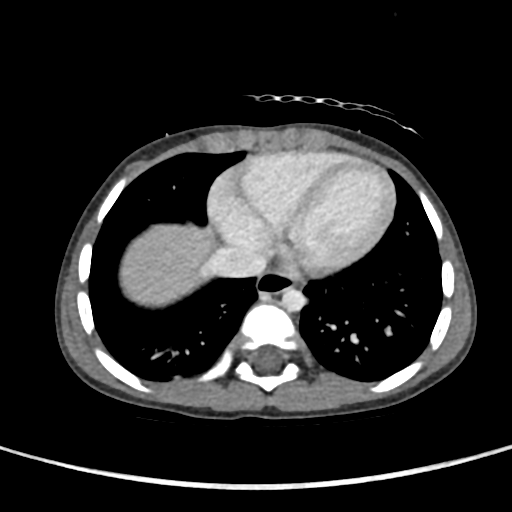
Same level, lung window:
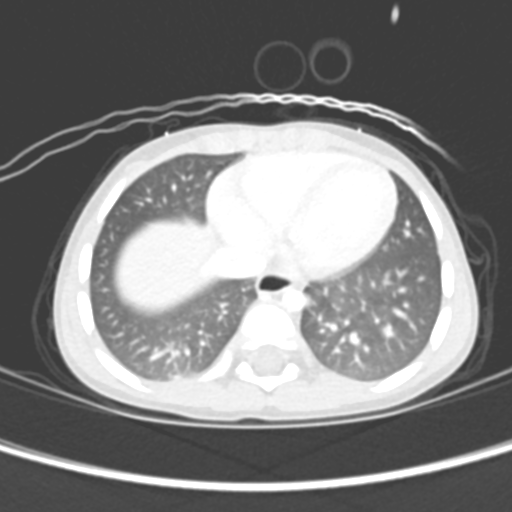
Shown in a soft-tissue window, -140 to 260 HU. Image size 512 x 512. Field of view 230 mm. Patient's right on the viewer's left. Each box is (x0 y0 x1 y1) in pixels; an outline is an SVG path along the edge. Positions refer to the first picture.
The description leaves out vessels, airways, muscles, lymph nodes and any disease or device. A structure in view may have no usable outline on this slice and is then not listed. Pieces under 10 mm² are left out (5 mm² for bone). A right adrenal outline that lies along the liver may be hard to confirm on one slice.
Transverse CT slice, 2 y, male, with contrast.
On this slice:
Right lung: outline M237 152L241 157L218 173L209 185L205 195L204 221L200 223L184 217L148 223L124 244L117 259L114 280L121 299L147 314L167 311L219 280H252L253 299L234 334L206 368L200 371L179 369L176 360L181 351L170 342L161 350L156 348L149 358L155 360L169 354L167 361L173 364V369L166 377L149 379L138 375L108 349L94 322L90 270L92 252L104 220L125 189L158 164L182 154Z
Liver: outline M162 225L206 230L215 236L217 245L198 270L200 276H207L203 282L162 305H145L126 295L120 282V269L130 245L146 231Z
Heart: outline M310 150L350 154L379 166L393 185L394 208L385 229L360 257L322 275L301 276L254 261L234 250L216 231L207 204L214 181L238 162L265 153Z
Spinal canal: outline M263 346H272L278 349L282 354V362L280 367L277 370L270 373H264L259 371L254 366L253 363L254 353Z
Esophagus: outline M268 272H278L287 275L294 279L296 284L291 288L280 293L261 292L257 289V280L260 276Z
Left lung: outline M395 174L417 197L433 231L440 262L441 301L425 346L410 362L378 379H358L320 362L303 337L300 331L302 311L312 303L305 289L312 282L338 279L380 243L396 213Z with a hole M387 323L395 334L391 338L381 330Z with a hole M351 331H355L368 346L367 352L347 341L339 342Z
Skeleton: (77 292 93 333); (78 244 91 281); outline M97 350L106 354L116 363L136 377L139 383L148 391L139 390L112 374L99 360L96 355Z; outline M121 180L125 181L123 187L107 212L101 220L98 221V214L102 204L112 189Z; (201 352 230 380); outline M243 362L249 366L252 373L257 377L280 376L288 364H293L298 369L293 379L282 382L270 390H267L259 384L241 378L240 374L236 371V369Z; outline M260 305L274 306L282 310L287 315L291 321L294 332L292 335L286 337L285 340L287 342L292 341L295 344V347L282 348L272 343H264L252 349L243 346L252 340L242 331L245 319L254 308Z; outline M418 362L420 363V366L414 374L399 385L386 391L380 392L374 391L372 389L392 375Z; (420 193 442 237); (431 307 451 349); (442 261 454 296)
Outer skin contour: outline M291 122L336 124L383 141L415 168L438 198L457 234L475 293V332L461 362L428 389L395 405L309 419H199L132 405L105 395L84 382L68 364L60 348L55 323L56 286L71 236L90 201L110 174L138 149L171 134L206 126H266Z